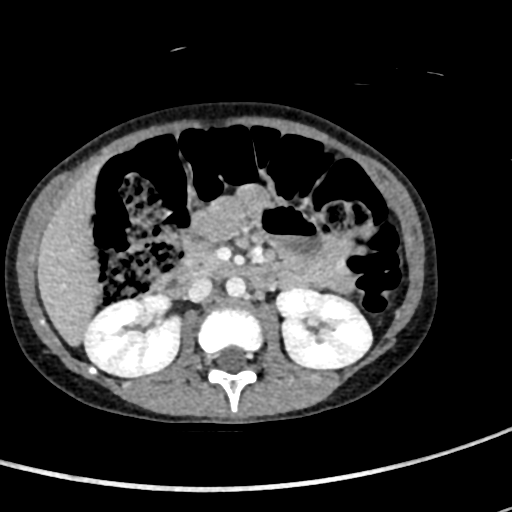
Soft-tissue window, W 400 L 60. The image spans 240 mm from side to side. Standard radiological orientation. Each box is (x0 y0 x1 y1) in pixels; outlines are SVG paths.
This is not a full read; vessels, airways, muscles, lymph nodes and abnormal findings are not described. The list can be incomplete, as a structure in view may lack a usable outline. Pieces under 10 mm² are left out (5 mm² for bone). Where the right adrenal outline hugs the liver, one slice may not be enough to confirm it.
Axial CT, 5-year-old girl, contrast given.
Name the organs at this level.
Liver, right kidney, large intestine, duodenum, small intestine, pancreas, spinal canal and left kidney.
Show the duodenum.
At (162 264 193 298); outline M234 266L267 269L273 273V280L267 288L258 289L255 287L253 281L248 277L226 275V268Z.
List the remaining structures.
Liver: outline M98 163L88 226L101 296L79 342L72 345L58 331L42 301L38 248L46 225L63 197Z
Right kidney: outline M151 295L169 299V309L161 314L145 313L123 325L120 331L146 332L176 314L180 319V339L172 362L157 372L127 378L100 369L89 358L83 342L91 322L112 304Z
Large intestine: outline M230 123H254L308 136L349 154L364 167L387 204L401 246L403 279L383 312L371 315L361 307L360 292L355 287L356 276L345 264L349 255H365V245L325 233L308 196L292 203L259 183H247L228 186L219 197L193 212L191 224L182 235L185 251L182 263L161 278L160 293L116 300L92 317L101 303L103 291L98 279V257L90 226L101 163L117 152L158 134L193 126Z
Small intestine: outline M251 184L265 188L280 201L312 217L325 235L366 248L363 254L353 252L343 258L345 269L354 277L352 293L341 295L306 286L280 289L273 270L277 253L250 218L243 220L208 250L191 253L186 250L184 234L192 225L195 212L222 196L232 195L240 186Z
Pancreas: (185 251 225 278)
Spinal canal: (217 349 246 373)
Left kidney: outline M295 288L328 293L350 301L371 328L372 343L368 351L355 363L338 369H310L293 361L284 346V318L276 306V298L280 293Z
Bones: (198 309 261 353); outline M212 370H220L233 375L242 371L249 370L255 374V381L247 383L240 390L236 411H232L230 399L224 388L219 383L211 382L209 380L208 375Z
Skin surface: outline M220 101L268 102L310 112L350 132L404 174L425 206L435 242L437 298L427 333L410 358L377 388L348 404L306 417L245 425L159 423L83 403L46 379L25 356L14 334L1 290V257L15 219L31 191L54 166L103 132L163 108Z